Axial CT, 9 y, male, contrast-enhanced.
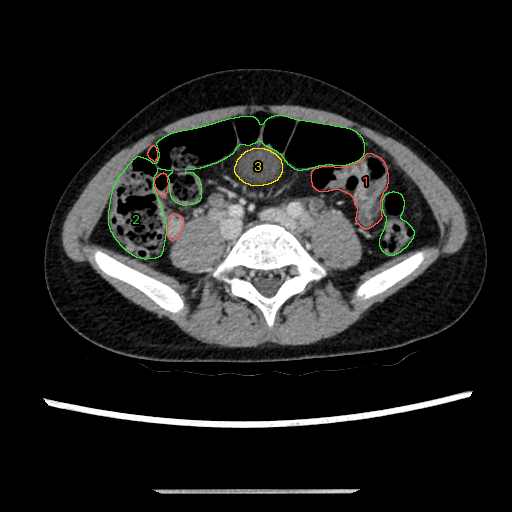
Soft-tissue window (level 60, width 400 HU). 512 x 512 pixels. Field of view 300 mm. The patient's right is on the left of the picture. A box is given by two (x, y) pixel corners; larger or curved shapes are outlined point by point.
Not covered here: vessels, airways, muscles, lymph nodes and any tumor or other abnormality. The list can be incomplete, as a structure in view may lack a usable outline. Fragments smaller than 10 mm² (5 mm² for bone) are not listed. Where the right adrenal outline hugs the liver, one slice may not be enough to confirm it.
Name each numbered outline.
1: small intestine
2: large intestine
3: urinary bladder
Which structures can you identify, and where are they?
| Structure | Location |
|---|---|
| Large intestine | outline (274, 115) (350, 128) (363, 139) (363, 156) (346, 165) (326, 164) (297, 170) (261, 141) (240, 144) (232, 154) (216, 163) (185, 170) (193, 172) (201, 184) (200, 200) (186, 205) (175, 202) (170, 196) (168, 175) (172, 171) (158, 168) (153, 185) (166, 223) (161, 255) (146, 259) (136, 257) (119, 244) (108, 225) (108, 209) (114, 183) (132, 159) (140, 156) (155, 163) (159, 156) (156, 142) (172, 132) (239, 116) (253, 116) (262, 124); (379, 191)-(414, 255) |
| Small intestine | (147, 145)-(157, 161); (154, 172)-(168, 197); (167, 213)-(183, 240); outline (366, 153) (372, 153) (384, 161) (388, 173) (388, 183) (380, 201) (382, 217) (373, 226) (365, 229) (355, 220) (357, 208) (353, 198) (348, 193) (339, 189) (318, 191) (312, 186) (310, 175) (314, 168) (321, 166) (342, 167) (356, 163) |
| Urinary bladder | (234, 148)-(282, 185) |
| Skeleton | outline (98, 251) (165, 284) (179, 296) (183, 306) (179, 310) (172, 312) (160, 306) (135, 286) (107, 274) (96, 262) (95, 255); outline (262, 224) (276, 225) (289, 232) (324, 271) (319, 278) (308, 281) (300, 292) (292, 294) (279, 306) (271, 325) (259, 307) (244, 297) (233, 294) (232, 285) (226, 280) (235, 278) (246, 281) (262, 296) (271, 298) (288, 279) (300, 275) (295, 264) (270, 269) (257, 269) (240, 264) (225, 268) (214, 275) (241, 236); outline (418, 253) (422, 254) (422, 260) (417, 267) (406, 276) (383, 291) (369, 297) (358, 295) (357, 293) (359, 288) (366, 281) |
| Outer skin contour | outline (240, 68) (296, 72) (340, 88) (399, 125) (447, 165) (475, 207) (486, 249) (481, 287) (459, 319) (435, 335) (396, 349) (323, 359) (228, 364) (165, 363) (128, 357) (87, 340) (62, 317) (48, 292) (44, 254) (52, 216) (70, 181) (119, 128) (164, 93) (206, 74) |